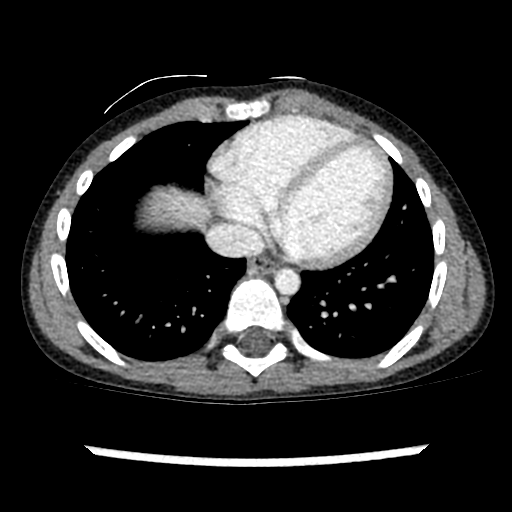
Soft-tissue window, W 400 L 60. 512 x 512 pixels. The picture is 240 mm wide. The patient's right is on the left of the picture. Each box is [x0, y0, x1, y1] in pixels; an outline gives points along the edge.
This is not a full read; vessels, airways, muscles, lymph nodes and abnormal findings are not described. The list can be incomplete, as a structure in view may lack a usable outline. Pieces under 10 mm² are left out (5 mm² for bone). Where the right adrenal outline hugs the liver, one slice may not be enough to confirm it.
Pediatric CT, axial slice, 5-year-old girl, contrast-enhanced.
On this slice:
| Structure | Location |
|---|---|
| Spinal canal | [238, 326, 272, 356] |
| Right lung | outline 184,122 238,126 208,152 199,179 181,179 171,173 147,182 127,202 121,222 123,234 133,244 161,244 180,238 198,238 220,258 243,260 245,267 231,285 223,314 198,347 173,357 146,359 115,347 86,318 70,285 66,261 68,239 76,209 94,179 147,136 with a hole 192,305 206,315 203,321 198,316 191,317 189,308 with a hole 141,311 144,312 142,322 130,330 |
| Left lung | outline 395,166 413,185 431,235 431,280 425,300 402,335 384,349 362,353 366,350 358,337 342,324 335,340 341,347 345,346 345,335 354,347 347,344 340,352 322,351 302,334 290,318 288,307 309,273 323,285 331,274 341,273 349,280 360,270 354,259 374,242 392,207 with a hole 393,271 398,272 400,282 391,284 387,292 374,292 373,284 with a hole 328,287 333,293 328,302 338,306 340,320 330,319 324,328 316,309 309,305 314,301 313,294 322,297 with a hole 350,296 357,303 371,300 374,310 370,313 360,307 360,314 353,314 345,306 |
| Heart | outline 282,114 314,116 356,130 378,144 389,160 393,177 392,197 379,230 358,253 326,269 300,269 264,252 245,257 223,256 213,251 205,238 213,218 205,185 204,169 208,159 236,131 |
| Esophagus | [247, 255, 278, 277] |
| Liver | outline 155,185 189,190 204,196 211,213 211,218 205,228 202,231 143,231 136,228 135,211 138,201 145,192 |
| Bones | [50, 254, 68, 294]; [56, 208, 70, 240]; [76, 170, 92, 194]; outline 79,322 83,322 86,324 106,342 115,351 118,357 123,362 123,365 117,364 108,359 89,343 78,329 77,325; [109, 136, 134, 160]; outline 279,343 286,349 285,356 282,359 263,369 256,376 225,357 223,354 224,348 228,345 231,345 246,358 263,358; [226, 101, 268, 119]; [226, 279, 283, 330]; outline 293,330 297,332 299,337 309,347 329,358 319,360 301,352 294,344 292,338; [374, 135, 402, 163]; outline 418,326 421,326 422,330 416,342 392,364 386,367 379,366 380,362 391,349; [416, 178, 430, 206]; [429, 261, 446, 307]; [433, 220, 445, 254] |
| Skin surface | outline 282,77 328,84 379,106 416,132 442,162 473,215 492,270 493,307 489,321 476,342 442,369 400,385 340,397 241,405 141,395 84,379 53,362 38,346 26,322 21,299 21,268 26,239 36,212 70,155 112,117 154,96 189,86 248,85 |